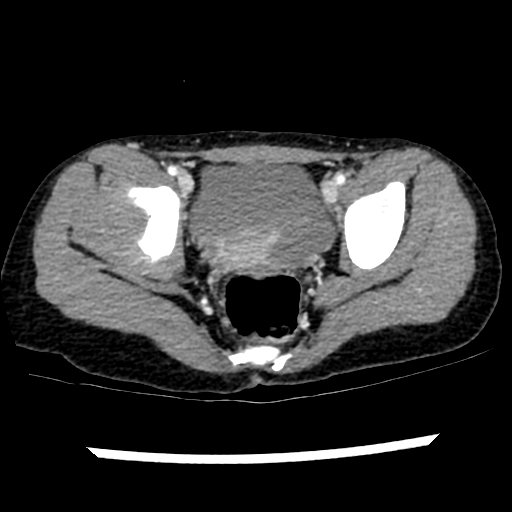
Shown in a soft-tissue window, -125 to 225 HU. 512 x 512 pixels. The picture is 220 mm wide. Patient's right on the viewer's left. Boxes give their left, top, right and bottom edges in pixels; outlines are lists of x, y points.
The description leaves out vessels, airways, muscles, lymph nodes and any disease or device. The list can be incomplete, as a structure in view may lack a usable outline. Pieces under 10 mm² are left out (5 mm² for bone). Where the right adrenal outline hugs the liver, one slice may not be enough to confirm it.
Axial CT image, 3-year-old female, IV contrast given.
Structures:
| Label | Position |
|---|---|
| Urinary bladder | outline (264, 164) (305, 169) (319, 199) (319, 216) (219, 239) (203, 239) (194, 235) (189, 226) (189, 216) (199, 195) (202, 170) (207, 166); about 14.4 cm² on this slice |
| Rectum | outline (269, 272) (284, 272) (298, 279) (302, 289) (299, 324) (292, 337) (283, 343) (248, 343) (235, 333) (226, 320) (222, 309) (224, 285) (235, 274); about 9.3 cm² on this slice |
| Uterus and cervix | outline (255, 232) (275, 232) (278, 235) (277, 241) (272, 250) (260, 262) (255, 264) (243, 263) (232, 256) (226, 249) (225, 244) (229, 239); about 2.4 cm² on this slice |
| Skeleton | outline (160, 186) (167, 186) (176, 194) (179, 200) (179, 216) (175, 243) (171, 252) (152, 261) (138, 244) (138, 241) (144, 234) (150, 216) (142, 207) (134, 203) (135, 199) (130, 197) (128, 193) (134, 187) (155, 188); outline (262, 346) (275, 348) (278, 351) (275, 356) (277, 358) (288, 354) (290, 356) (286, 359) (283, 366) (278, 370) (274, 370) (272, 368) (274, 364) (274, 361) (272, 359) (267, 360) (261, 364) (252, 361) (234, 364) (229, 358) (231, 355) (242, 353) (246, 350); outline (396, 181) (404, 186) (405, 200) (403, 223) (397, 242) (381, 263) (372, 268) (361, 268) (352, 261) (347, 249) (344, 228) (346, 212) (356, 200) (379, 192) (391, 182) |
| Outer skin contour | outline (224, 130) (400, 138) (426, 145) (451, 159) (465, 171) (482, 194) (497, 238) (500, 287) (494, 309) (480, 332) (467, 344) (442, 355) (309, 384) (261, 387) (232, 394) (178, 393) (102, 379) (58, 357) (23, 345) (15, 336) (1, 303) (4, 299) (1, 255) (28, 201) (44, 178) (67, 158) (105, 140) (133, 135) |